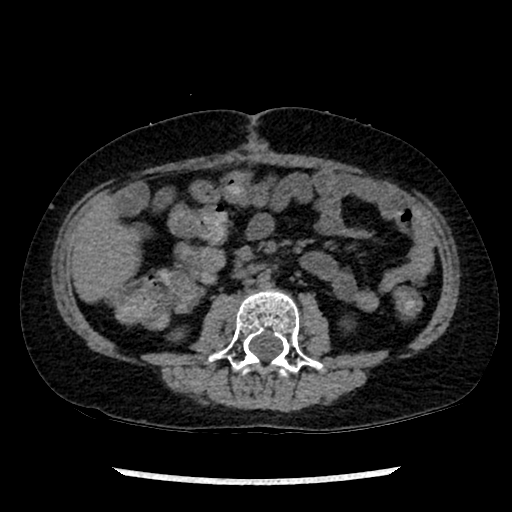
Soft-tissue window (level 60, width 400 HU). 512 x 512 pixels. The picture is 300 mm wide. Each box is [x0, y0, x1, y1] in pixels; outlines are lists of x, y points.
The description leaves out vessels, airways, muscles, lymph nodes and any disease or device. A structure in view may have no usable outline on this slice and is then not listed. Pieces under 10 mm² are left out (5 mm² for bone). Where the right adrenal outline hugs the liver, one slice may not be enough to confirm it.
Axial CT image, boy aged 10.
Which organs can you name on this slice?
Liver, large intestine, small intestine, right kidney, duodenum and left kidney.
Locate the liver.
Outline 106,196 110,198 118,222 137,242 140,262 130,277 99,298 87,302 78,295 74,287 73,247 84,217.
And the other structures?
Large intestine: outline 243,169 252,171 256,177 272,171 277,178 263,208 222,203 230,226 223,245 226,260 217,274 216,283 206,288 204,297 194,309 185,315 173,316 163,329 152,330 138,323 121,323 104,297 151,268 172,266 173,245 177,239 168,228 168,214 180,200 193,207 201,206 189,194 188,185 195,179 215,181 224,173; [392, 285, 426, 322]
Small intestine: [112, 183, 176, 219]; [128, 221, 155, 241]; [244, 212, 275, 241]; outline 316,170 379,182 408,198 420,210 429,227 434,256 432,268 425,275 425,285 417,286 406,280 397,282 380,297 377,307 368,312 337,298 326,281 298,263 297,259 307,252 327,253 339,265 347,264 351,268 360,290 376,292 388,269 407,263 406,255 414,244 408,234 399,231 392,221 380,215 375,204 363,199 343,197 341,220 348,227 369,230 375,237 320,234 313,225 321,215 311,202 301,204 293,199 282,211 270,208 273,190 285,176 293,172 308,175
Right kidney: [164, 324, 189, 343]
Duodenum: outline 252,264 269,265 245,277 233,277 235,272 241,268
Left kidney: [338, 314, 357, 332]
Bones: outline 261,292 277,292 292,301 298,318 297,346 305,357 320,363 320,368 304,363 297,371 292,371 273,364 272,361 283,351 283,342 277,335 260,333 255,334 248,343 248,349 258,361 236,369 229,356 217,357 211,361 209,359 232,342 243,302
Skin surface: outline 286,106 313,108 353,118 396,136 423,153 456,190 487,251 499,300 495,343 474,386 460,400 439,411 386,425 334,433 267,428 157,429 117,421 61,398 44,381 28,353 20,321 20,287 26,256 38,224 67,177 108,142 147,124 201,110 259,112